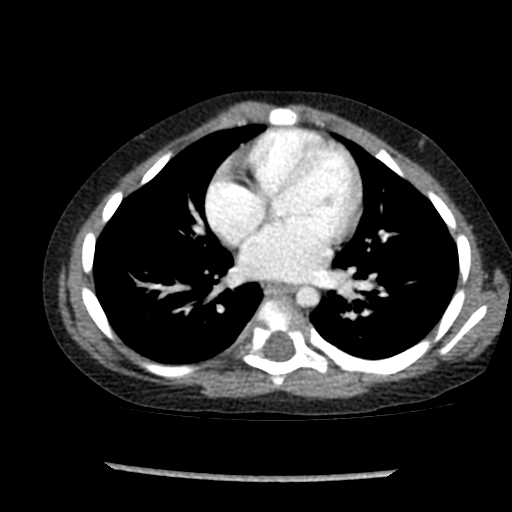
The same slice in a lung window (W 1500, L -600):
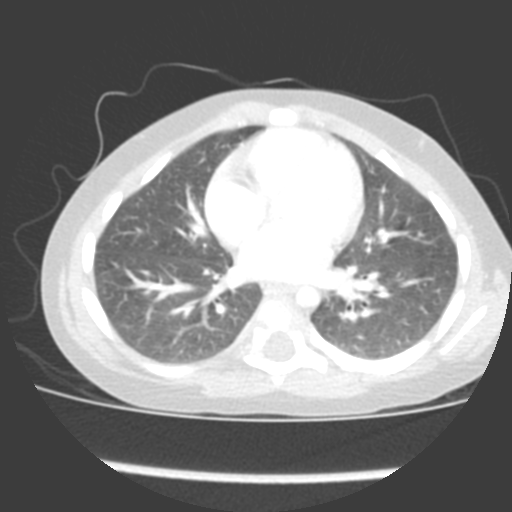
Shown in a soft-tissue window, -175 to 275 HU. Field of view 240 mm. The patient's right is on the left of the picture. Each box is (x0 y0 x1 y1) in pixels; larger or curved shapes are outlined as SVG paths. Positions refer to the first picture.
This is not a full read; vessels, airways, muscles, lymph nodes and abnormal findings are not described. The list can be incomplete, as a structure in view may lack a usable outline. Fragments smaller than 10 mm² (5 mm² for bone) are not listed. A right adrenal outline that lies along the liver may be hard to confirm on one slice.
Axial CT image, male aged 4, with intravenous and oral contrast.
Structures:
Vertebral canal: outline M275 336H284L290 340L292 344V352L287 359L275 360L267 356L266 343L270 338Z
Right lung: outline M245 126H255L258 130L239 142L219 162L207 182L203 200L196 204L190 189L185 190L186 211L191 217L187 223L189 232L175 228L193 243L198 238L213 236L229 254L232 263L225 267L224 272L205 267L202 273L214 281L206 292L168 312L172 316L180 314L186 318L199 307L201 321L197 325L213 330L208 324V305L212 304L215 312L223 316L228 308L221 294L227 290L233 294L237 288L256 284L261 297L233 340L212 355L181 361H161L145 355L123 339L100 302L94 275L98 240L120 205L153 180L177 156L211 134Z with a hole M127 269L139 279L158 281L161 278L164 283H171L176 277L196 288L155 302L156 292L146 295L142 288L131 286L133 282L125 272Z
Left lung: outline M346 141L361 147L425 197L445 224L457 252L455 287L438 320L418 341L386 357L353 355L326 340L310 320L311 313L330 292L350 306L341 316L352 321L370 313L368 309L356 310V301L363 300L372 291L380 296L387 294L377 281L375 272L364 278L355 277L357 269L354 266L343 269L333 264L336 255L353 237L363 214L362 177Z with a hole M381 228L390 234L384 242L377 236Z
Heart: outline M275 126L314 129L329 135L345 148L359 172V218L351 234L336 246L325 276L316 283L276 278L259 280L244 275L236 268L231 251L218 238L206 216V195L221 164L260 133Z
Esophagus: (263 281 296 296)
Bone: (82 233 95 271); outline M84 288L89 290L95 296L105 316L111 337L101 330L89 314L82 297V291Z; (102 192 121 221); outline M167 154H169V157L164 165L150 179L143 183L142 179L146 172L160 158Z; (147 365 191 376); outline M294 331H298L302 335L304 343L309 349L324 358L326 362V370L324 372H321L313 367L300 366L284 374H280L279 376L283 379L281 383L277 384L273 380L275 377L273 374L249 364L244 359L245 356L250 354L258 355L261 358L275 362H284L291 359L296 353V348L288 333Z; outline M267 302H273L280 311L287 314L289 317L287 328L285 330L277 329L272 331L261 347L253 351V338L255 328H261L264 330H268L270 328L266 321L259 317L263 306Z; (270 109 296 124); outline M312 328L323 340L338 350L352 357L367 361H377L391 358L422 342H428V346L416 360L403 369L393 373L378 374L358 370L351 371L344 369L322 349L312 343L310 340V330Z; outline M381 150H383L395 162L402 173L401 175L376 156Z; (429 192 455 227); outline M460 291H462L464 295L460 310L447 330L438 339H436L442 318L453 298Z; outline M482 306L486 307L483 316L445 353H442L441 350L455 337L472 314Z; (457 235 470 280)
Body surface (skin): outline M247 90L317 91L362 102L423 133L461 170L500 231L510 241L511 249L510 303L489 358L473 378L426 401L357 415L179 412L143 407L120 399L92 381L66 356L48 323L42 276L50 238L70 200L102 162L147 128L208 98Z